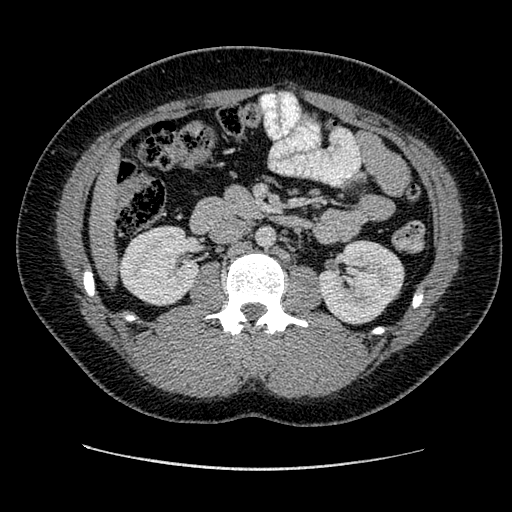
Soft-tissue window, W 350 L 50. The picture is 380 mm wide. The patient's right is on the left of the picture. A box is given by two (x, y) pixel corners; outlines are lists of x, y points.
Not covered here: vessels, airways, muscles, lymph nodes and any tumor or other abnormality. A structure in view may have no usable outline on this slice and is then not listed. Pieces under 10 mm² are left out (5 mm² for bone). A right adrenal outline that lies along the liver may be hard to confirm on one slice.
Axial CT image, girl, 14 years old, with intravenous and oral contrast.
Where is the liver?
Outline (115, 152) (118, 155) (118, 171) (112, 198) (112, 216) (117, 275) (110, 288) (99, 274) (92, 256) (89, 219) (98, 173) (106, 160); 15.0 cm².
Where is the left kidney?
Outline (358, 240) (385, 246) (400, 260) (404, 275) (393, 296) (376, 315) (365, 322) (347, 324) (327, 309) (317, 278) (338, 263) (347, 244); 28.0 cm².
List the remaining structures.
Spinal canal: outline (250, 303) (259, 304) (264, 307) (263, 312) (256, 318) (248, 318) (243, 313) (243, 306)
Pancreas: outline (229, 186) (239, 186) (243, 188) (268, 210) (256, 219) (240, 218) (239, 216) (245, 207) (243, 205) (239, 205) (231, 201) (228, 201) (225, 198) (224, 192); 4.5 cm²
Duodenum: outline (208, 198) (217, 198) (223, 202) (240, 206) (244, 209) (244, 211) (236, 216) (220, 221) (207, 231) (195, 233) (190, 225) (192, 213) (195, 207) (201, 201); outline (272, 215) (300, 216) (311, 222) (312, 224) (306, 228) (289, 228) (275, 221) (271, 217); 8.7 cm²
Small intestine: outline (275, 89) (292, 91) (325, 138) (337, 126) (351, 132) (368, 130) (408, 164) (411, 176) (388, 218) (363, 226) (354, 237) (342, 243) (326, 245) (315, 240) (310, 230) (320, 214) (329, 208) (354, 209) (366, 191) (360, 182) (351, 189) (342, 189) (280, 175) (269, 169) (270, 143) (260, 96); 63.3 cm²
Large intestine: outline (164, 120) (211, 124) (215, 134) (213, 145) (202, 161) (190, 167) (172, 170) (143, 167) (147, 173) (165, 183) (165, 213) (153, 227) (131, 237) (123, 237) (116, 232) (113, 215) (120, 165) (124, 159) (135, 158) (144, 132); outline (248, 101) (254, 102) (259, 107) (257, 125) (240, 135) (224, 132) (216, 119) (216, 110) (223, 105); (326, 118)-(343, 131); outline (413, 220) (418, 220) (423, 224) (425, 238) (421, 247) (414, 255) (406, 255) (400, 253) (395, 249) (392, 244) (391, 238) (392, 234) (397, 228); (406, 183)-(419, 199); 49.1 cm²
Right kidney: outline (167, 224) (174, 224) (182, 230) (187, 252) (199, 268) (194, 282) (185, 293) (167, 305) (158, 306) (142, 300) (124, 285) (120, 278) (120, 267) (126, 248) (135, 237); 26.0 cm²
Bones: outline (85, 272) (91, 273) (94, 288) (94, 292) (92, 295) (88, 293) (84, 285); (126, 316)-(133, 320); outline (249, 254) (266, 255) (279, 265) (284, 275) (284, 291) (280, 297) (282, 310) (289, 316) (304, 320) (307, 323) (305, 327) (289, 323) (282, 331) (276, 329) (270, 333) (266, 323) (257, 323) (267, 311) (266, 306) (258, 301) (246, 302) (240, 306) (245, 320) (238, 322) (242, 327) (236, 334) (225, 330) (218, 317) (207, 317) (225, 308) (229, 299) (226, 288) (229, 267) (238, 258); (373, 327)-(383, 333); (412, 295)-(422, 306)
Skin surface: outline (216, 46) (312, 50) (375, 66) (414, 88) (447, 116) (474, 151) (489, 180) (501, 224) (501, 268) (493, 300) (477, 328) (446, 361) (405, 396) (379, 411) (326, 427) (298, 427) (260, 417) (242, 417) (220, 423) (178, 423) (152, 417) (102, 390) (50, 333) (24, 293) (16, 261) (18, 216) (30, 176) (52, 137) (85, 102) (123, 76) (175, 54)